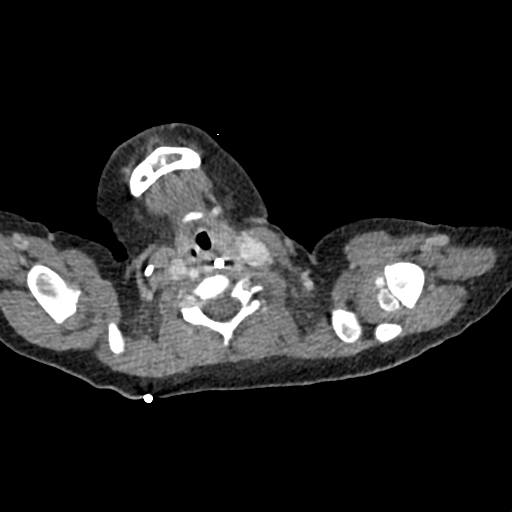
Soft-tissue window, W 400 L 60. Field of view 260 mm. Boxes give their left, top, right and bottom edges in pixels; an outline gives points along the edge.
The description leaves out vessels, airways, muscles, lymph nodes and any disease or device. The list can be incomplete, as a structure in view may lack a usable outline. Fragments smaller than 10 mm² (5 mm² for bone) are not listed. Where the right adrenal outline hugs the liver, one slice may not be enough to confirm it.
Pediatric CT, axial slice, 3 y, boy, contrast given.
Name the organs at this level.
Spinal canal and esophagus.
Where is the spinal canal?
At left=203, top=296, right=241, bottom=321.
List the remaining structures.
Esophagus: left=203, top=255, right=241, bottom=273
Skeleton: outline (38, 265) (50, 269) (61, 278) (68, 288) (79, 292) (74, 312) (61, 322) (57, 322) (43, 308) (30, 290) (27, 281) (28, 274) (33, 267); left=109, top=324, right=123, bottom=353; outline (160, 147) (188, 148) (198, 155) (199, 164) (197, 167) (173, 169) (162, 174) (139, 195) (133, 194) (130, 188) (130, 179) (133, 171) (154, 150); outline (242, 280) (242, 286) (245, 290) (249, 291) (255, 286) (260, 287) (250, 295) (246, 304) (249, 305) (255, 300) (259, 304) (251, 313) (245, 316) (237, 324) (232, 330) (227, 342) (225, 342) (224, 337) (220, 332) (205, 325) (194, 324) (184, 318) (182, 313) (183, 308) (197, 306) (206, 317) (215, 322) (226, 323) (231, 321) (243, 307) (241, 301) (232, 295) (232, 291) (236, 285); left=185, top=212, right=201, bottom=220; left=194, top=275, right=227, bottom=299; left=332, top=310, right=359, bottom=341; left=376, top=324, right=401, bottom=341; left=378, top=262, right=423, bottom=310
Outer skin contour: outline (167, 123) (195, 126) (214, 138) (249, 175) (273, 221) (300, 242) (314, 242) (338, 226) (374, 217) (510, 227) (510, 293) (462, 332) (404, 363) (369, 375) (309, 385) (213, 390) (157, 399) (134, 399) (91, 385) (1, 345) (1, 211) (53, 229) (107, 241) (110, 231) (96, 201) (98, 182) (107, 160) (129, 138)